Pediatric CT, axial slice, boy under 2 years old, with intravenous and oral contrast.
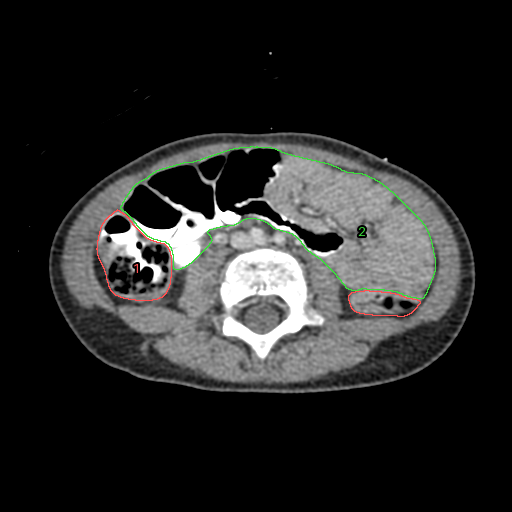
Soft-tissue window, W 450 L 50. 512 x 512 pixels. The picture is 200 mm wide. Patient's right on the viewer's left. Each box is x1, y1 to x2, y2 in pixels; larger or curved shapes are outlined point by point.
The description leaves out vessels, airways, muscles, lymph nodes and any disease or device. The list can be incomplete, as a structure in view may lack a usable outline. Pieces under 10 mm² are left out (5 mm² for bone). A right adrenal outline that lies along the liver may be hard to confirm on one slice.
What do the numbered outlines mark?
1: large intestine
2: small intestine
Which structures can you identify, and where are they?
Small intestine: outline [250, 146, 271, 147, 328, 163, 347, 172, 362, 173, 392, 191, 422, 221, 431, 239, 435, 271, 424, 297, 410, 297, 383, 289, 348, 289, 294, 235, 255, 218, 210, 229, 207, 232, 212, 240, 209, 245, 191, 263, 174, 269, 169, 245, 147, 236, 120, 208, 132, 187, 156, 170]
Large intestine: outline [117, 209, 147, 238, 164, 243, 168, 247, 171, 255, 171, 277, 169, 287, 162, 297, 135, 300, 120, 297, 110, 290, 96, 248, 102, 223]; x1=348 y1=290 x2=420 y2=316
Skeleton: outline [256, 249, 280, 251, 289, 254, 297, 262, 306, 287, 304, 313, 311, 320, 314, 314, 323, 319, 321, 323, 307, 323, 295, 332, 283, 334, 262, 358, 249, 343, 240, 337, 226, 335, 222, 330, 225, 318, 230, 316, 254, 333, 262, 335, 278, 326, 290, 313, 286, 301, 277, 294, 255, 293, 241, 299, 228, 310, 226, 308, 220, 289, 229, 264, 239, 255]
Outer skin contour: outline [288, 132, 334, 138, 380, 156, 419, 177, 453, 210, 471, 247, 474, 289, 463, 325, 444, 352, 423, 369, 401, 379, 360, 388, 310, 393, 225, 392, 158, 382, 117, 369, 91, 353, 60, 311, 49, 272, 54, 236, 75, 203, 114, 171, 172, 142, 210, 134, 263, 136]